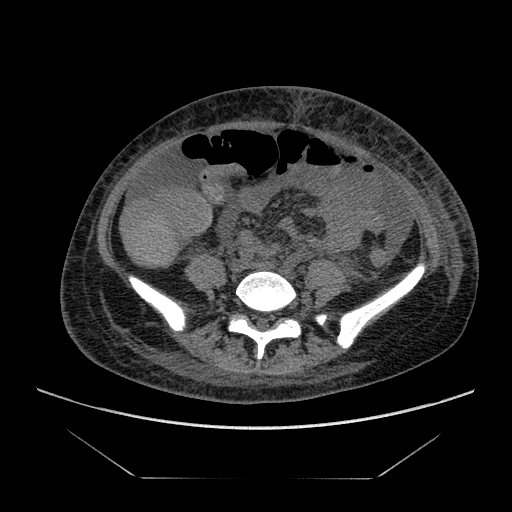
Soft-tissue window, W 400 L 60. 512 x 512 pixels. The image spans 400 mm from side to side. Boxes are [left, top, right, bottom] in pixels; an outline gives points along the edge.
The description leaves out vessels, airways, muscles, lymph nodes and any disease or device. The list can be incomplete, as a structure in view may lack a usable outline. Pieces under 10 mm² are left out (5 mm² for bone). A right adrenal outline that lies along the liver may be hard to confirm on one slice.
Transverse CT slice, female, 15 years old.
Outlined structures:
Large intestine at outline 225,127 271,133 289,128 306,132 309,137 304,154 285,174 270,170 260,175 233,175 233,190 210,209 208,228 164,267 146,268 134,264 128,258 119,234 118,219 123,206 133,198 174,183 197,193 200,189 197,178 204,165 187,158 180,149 180,142 190,134 214,132; outline 373,248 381,248 384,251 386,258 386,262 384,265 375,267 370,262 368,255 370,250; 72.6 cm². Small intestine at outline 312,135 361,154 377,167 381,176 383,194 378,207 385,226 377,233 365,229 357,246 350,251 312,249 293,240 278,226 288,216 301,235 324,236 324,221 301,212 303,207 320,203 306,191 282,189 254,214 244,210 238,201 238,192 244,186 257,184 272,174 286,176 305,157; 54.6 cm². Bones: outline 131,278 139,280 174,302 183,313 182,327 180,329 174,329 169,324 164,315 153,304 143,298 136,291 131,283; outline 240,319 244,320 252,329 260,332 273,330 280,324 288,320 293,320 299,326 299,334 296,337 277,337 271,339 264,346 263,353 259,357 258,345 253,338 244,333 230,330 229,326 231,322; outline 257,272 270,272 283,278 293,289 295,293 294,297 285,305 268,311 257,310 247,305 237,294 236,290 247,276; [317, 316, 325, 323]; outline 419,266 423,268 423,272 417,282 403,295 374,314 360,328 351,343 347,347 343,347 338,341 342,318 346,314 369,304 387,293. Skin surface: outline 256,86 317,88 346,96 376,110 409,133 453,186 467,211 475,235 477,288 463,332 440,355 391,379 359,389 301,401 244,405 183,397 141,385 96,364 72,340 60,305 62,271 82,209 102,173 135,137 171,112 212,94.